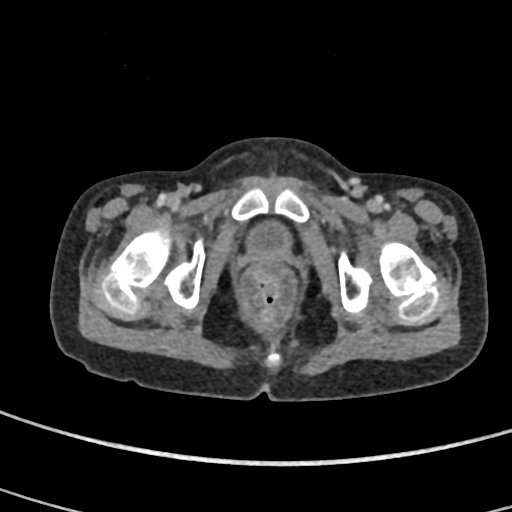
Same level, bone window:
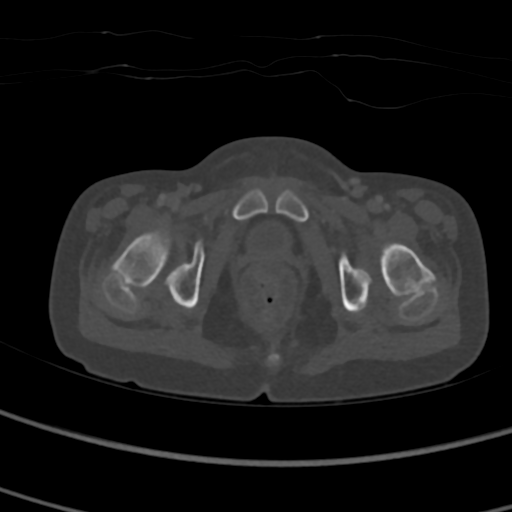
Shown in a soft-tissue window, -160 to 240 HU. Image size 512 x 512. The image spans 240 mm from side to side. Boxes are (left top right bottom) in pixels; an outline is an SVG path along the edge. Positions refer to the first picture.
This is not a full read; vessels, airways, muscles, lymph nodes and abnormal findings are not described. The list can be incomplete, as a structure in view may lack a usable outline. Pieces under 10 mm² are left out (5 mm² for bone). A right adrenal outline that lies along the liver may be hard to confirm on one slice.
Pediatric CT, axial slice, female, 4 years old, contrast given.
Outlined structures:
| Structure | Location |
|---|---|
| Bladder | outline M271 220L281 221L289 230L291 238L287 247L283 251L274 254H260L247 251L244 247V242L248 231L258 223Z; area 2.9 cm² |
| Rectum | outline M258 262L282 263L292 270L296 279L297 291L293 313L289 321L277 330H264L253 325L244 315L238 302L240 278L250 265Z; area 7.5 cm² |
| Upper right femur | outline M153 228L168 230L169 253L163 267L150 283L144 287L128 286L137 299V311L132 315H126L109 303L101 285L124 249L136 237Z; area 7.4 cm² |
| Upper left femur | outline M393 242L409 247L435 275L437 301L430 314L423 319L407 321L400 317L398 307L414 294L394 295L382 277L379 261L380 251L384 246Z; area 6.8 cm² |
| Remaining bones | outline M198 241L201 242L204 253V260L199 279L198 300L192 308H186L178 304L173 299L165 281L167 276L178 266L185 262L190 263L192 261L194 246Z; outline M256 189L264 195L267 201V211L256 213L242 220L236 219L232 215L234 207L246 194Z; outline M286 190L290 191L307 209L308 217L305 221H297L284 213L276 212V200Z; outline M343 253L345 254L350 265L353 268H360L364 270L371 279L368 286V296L365 306L356 312L348 311L343 306L341 299L338 263Z |
| Body surface (skin) | outline M256 137H285L309 142L356 170L424 178L451 189L463 199L480 233L488 295L486 336L478 354L464 369L434 385L346 401L229 400L168 393L102 377L62 350L50 320L51 278L64 224L82 194L98 182L122 174L187 168L227 144Z |